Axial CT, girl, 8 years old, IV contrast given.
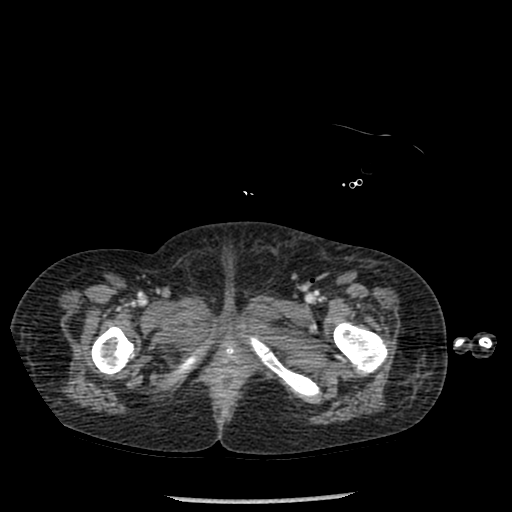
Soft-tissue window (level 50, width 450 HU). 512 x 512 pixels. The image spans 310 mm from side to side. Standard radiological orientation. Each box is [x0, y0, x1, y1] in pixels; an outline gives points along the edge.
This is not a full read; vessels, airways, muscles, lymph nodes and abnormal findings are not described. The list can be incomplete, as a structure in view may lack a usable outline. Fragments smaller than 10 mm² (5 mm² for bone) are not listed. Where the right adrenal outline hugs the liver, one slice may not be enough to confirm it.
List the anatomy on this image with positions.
[{"structure": "upper right femur", "location": ["[92, 326, 133, 373]"]},
{"structure": "upper left femur", "location": ["[333, 322, 387, 373]"]},
{"structure": "remaining bones", "location": ["[182, 358, 194, 369]", "outline 252,338 255,338 262,343 268,349 268,351 287,370 302,375 312,381 317,386 318,392 313,395 305,395 296,391 262,360 251,343"]},
{"structure": "body surface (skin)", "location": ["outline 238,221 278,224 377,250 400,260 426,282 441,308 451,350 441,391 418,422 388,437 306,453 248,455 217,447 191,453 170,453 127,447 85,435 68,426 53,411 34,383 12,330 18,303 36,278 54,263 79,252 101,248 150,251 185,230"]}]